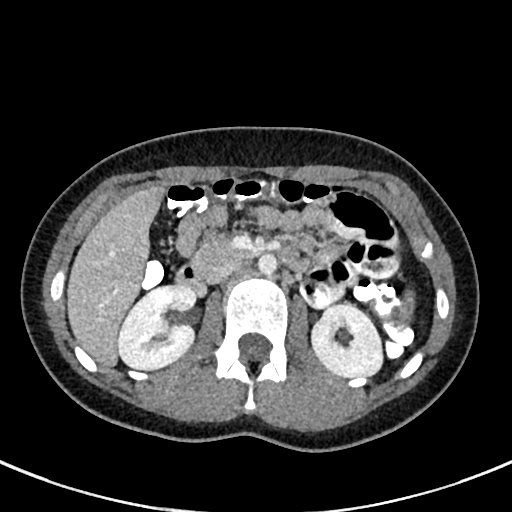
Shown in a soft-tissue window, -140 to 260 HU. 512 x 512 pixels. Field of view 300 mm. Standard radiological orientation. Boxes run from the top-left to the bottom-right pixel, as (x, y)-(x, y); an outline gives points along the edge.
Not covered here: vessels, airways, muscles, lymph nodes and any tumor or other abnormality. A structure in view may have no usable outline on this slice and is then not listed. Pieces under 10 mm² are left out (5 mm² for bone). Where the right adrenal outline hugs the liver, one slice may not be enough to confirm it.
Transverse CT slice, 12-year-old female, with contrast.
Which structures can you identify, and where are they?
Liver: outline (149, 187) (160, 187) (163, 192) (148, 226) (149, 250) (141, 285) (117, 331) (117, 362) (107, 366) (96, 361) (72, 331) (67, 309) (70, 273) (82, 243) (97, 222) (121, 201)
Right kidney: outline (174, 284) (192, 288) (195, 302) (186, 311) (167, 311) (164, 319) (170, 324) (184, 324) (193, 329) (194, 337) (190, 346) (177, 359) (154, 370) (140, 370) (129, 366) (118, 353) (118, 337) (124, 320) (147, 293) (161, 286)
Large intestine: (142, 258)-(164, 291); outline (234, 176) (297, 179) (313, 183) (340, 184) (345, 188) (310, 203) (283, 205) (268, 201) (250, 201) (241, 209) (234, 208) (228, 202) (217, 203) (202, 212) (193, 211) (179, 218) (173, 216) (166, 208) (165, 190) (170, 184) (208, 182); outline (360, 277) (388, 281) (395, 287) (401, 298) (399, 318) (402, 323) (414, 331) (414, 338) (405, 352) (395, 359) (390, 360) (387, 358) (382, 333) (373, 315) (352, 295) (354, 282)
Duodenum: outline (219, 236) (228, 238) (230, 247) (238, 250) (260, 252) (284, 247) (293, 248) (308, 258) (307, 266) (302, 274) (296, 274) (289, 270) (273, 253) (265, 253) (250, 266) (240, 269) (217, 266) (207, 274) (204, 296) (198, 297) (192, 285) (175, 282) (174, 277) (178, 269) (204, 243)
Small intestine: outline (223, 204) (227, 205) (227, 224) (222, 227) (209, 227) (205, 229) (200, 235) (193, 253) (186, 258) (181, 256) (175, 248) (175, 235) (178, 223) (191, 213) (202, 214) (212, 206); outline (341, 190) (365, 194) (391, 215) (400, 240) (402, 260) (390, 277) (377, 279) (359, 275) (343, 297) (322, 309) (315, 309) (300, 295) (300, 282) (312, 256) (335, 236) (334, 232) (323, 228) (295, 232) (257, 229) (248, 222) (247, 210) (251, 203) (255, 203) (272, 206) (282, 213) (287, 210) (300, 212) (305, 206)
Left kidney: outline (337, 304) (358, 309) (375, 328) (381, 343) (382, 362) (374, 373) (360, 377) (338, 375) (321, 363) (315, 355) (311, 342) (312, 330) (326, 309)
Spleen: (401, 286)-(415, 323)
Bones: (51, 272)-(63, 300); (75, 347)-(96, 371); (129, 371)-(147, 379); outline (250, 279) (269, 280) (282, 291) (286, 300) (285, 378) (278, 382) (258, 380) (262, 368) (270, 361) (273, 345) (257, 331) (244, 333) (237, 341) (237, 359) (245, 368) (251, 384) (234, 377) (219, 378) (216, 375) (218, 362) (215, 353) (226, 333) (227, 300) (236, 285); (245, 387)-(255, 409); (349, 377)-(365, 387); (400, 354)-(421, 377); (422, 243)-(431, 257); (437, 290)-(448, 317)
Skin surface: outline (224, 126) (319, 128) (376, 142) (414, 166) (459, 222) (473, 255) (479, 287) (473, 340) (461, 368) (448, 387) (424, 411) (398, 429) (359, 445) (326, 452) (297, 451) (254, 437) (175, 441) (121, 427) (89, 412) (61, 389) (39, 359) (22, 316) (20, 285) (28, 247) (49, 207) (89, 168) (123, 148) (177, 132)